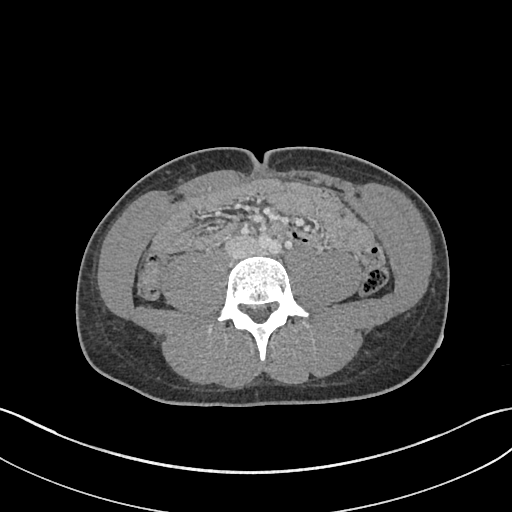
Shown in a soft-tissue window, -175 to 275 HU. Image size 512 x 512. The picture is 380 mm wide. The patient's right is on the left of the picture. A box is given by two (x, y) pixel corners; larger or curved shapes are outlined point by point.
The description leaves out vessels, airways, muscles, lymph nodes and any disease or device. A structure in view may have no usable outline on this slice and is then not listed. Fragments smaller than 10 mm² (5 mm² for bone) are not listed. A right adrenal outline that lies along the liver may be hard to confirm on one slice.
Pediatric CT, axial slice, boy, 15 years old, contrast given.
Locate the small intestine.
Outline (266, 178) (316, 186) (339, 197) (373, 232) (385, 263) (364, 266) (347, 249) (320, 250) (289, 238) (270, 235) (267, 228) (273, 220) (311, 234) (318, 234) (324, 229) (313, 219) (284, 214) (256, 198) (209, 209) (191, 224) (195, 231) (212, 232) (233, 219) (238, 220) (240, 226) (237, 229) (208, 247) (175, 253) (149, 248) (154, 235) (184, 204).
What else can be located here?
Large intestine: (137, 251)-(169, 301); (358, 266)-(389, 296)
Bones: outline (254, 256) (271, 258) (281, 264) (287, 274) (294, 301) (307, 313) (306, 316) (287, 316) (285, 323) (269, 335) (265, 357) (262, 360) (256, 340) (248, 330) (237, 328) (231, 318) (218, 319) (225, 305) (230, 272) (242, 260) with a hole (272, 301) (277, 301) (279, 307) (262, 324) (255, 323) (237, 308) (239, 303) (262, 304)
Skin surface: outline (294, 146) (325, 148) (366, 160) (407, 184) (434, 214) (447, 250) (449, 294) (443, 335) (425, 366) (406, 383) (371, 397) (329, 403) (249, 404) (241, 407) (165, 403) (97, 371) (84, 355) (78, 337) (78, 275) (92, 234) (123, 194) (159, 166) (198, 150) (231, 147) (260, 155)